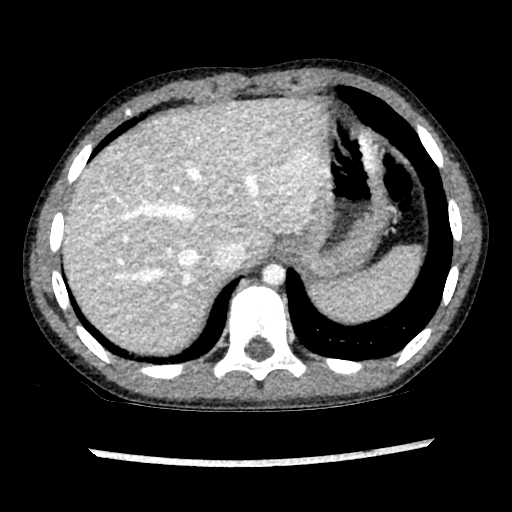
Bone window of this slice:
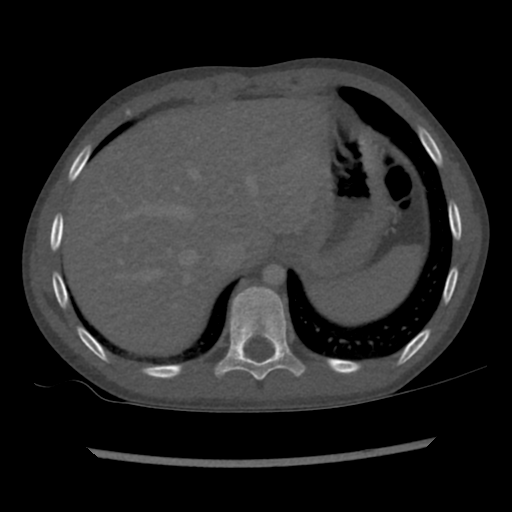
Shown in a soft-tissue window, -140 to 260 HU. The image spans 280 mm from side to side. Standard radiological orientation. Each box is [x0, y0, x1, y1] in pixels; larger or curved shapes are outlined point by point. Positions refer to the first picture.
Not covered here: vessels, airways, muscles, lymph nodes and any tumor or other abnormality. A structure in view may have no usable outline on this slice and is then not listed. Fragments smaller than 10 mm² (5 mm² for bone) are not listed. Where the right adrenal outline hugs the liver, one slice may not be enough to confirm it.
Transverse CT slice, 9-year-old male, contrast-enhanced.
Outlined structures:
| Organ or tissue | Where |
|---|---|
| Spinal canal | [244, 336, 273, 361] |
| Right lung | outline 82,319 104,338 112,347 100,342 98,338 87,329; outline 126,123 131,124 110,141 108,141 102,146 101,145 104,139 109,134; outline 232,283 233,287 229,294 227,306 225,309 225,320 219,336 216,341 206,351 194,357 188,358 186,356 186,352 197,342 205,330 217,298 222,291 |
| Left lung | outline 343,86 378,98 417,135 437,169 451,233 449,268 439,302 427,322 396,351 360,359 318,353 302,342 290,316 286,287 288,273 293,271 297,275 313,309 332,324 356,328 385,318 410,295 426,263 430,251 430,211 426,187 416,166 387,135 364,122 339,95 338,91 |
| Esophagus | [274, 238, 299, 262] |
| Liver | outline 310,97 319,99 323,107 325,174 324,198 312,226 299,236 282,237 276,241 263,263 231,274 211,300 198,334 176,353 161,356 134,353 96,329 74,297 62,259 64,227 74,188 90,162 127,131 167,110 253,99 |
| Spleen | outline 408,244 419,244 423,249 419,270 406,294 384,313 355,324 342,323 323,314 311,300 307,291 309,285 361,272 376,264 394,246 |
| Stomach | outline 327,99 344,105 369,134 387,222 375,251 361,269 321,280 309,275 300,266 298,258 300,239 316,224 326,198 324,101 |
| Large intestine | [378, 149, 416, 213] |
| Skeleton | [49, 213, 64, 251]; outline 55,271 60,275 67,292 68,304 65,308 63,308 59,304 53,291 51,279 52,274; outline 88,144 91,147 85,165 79,175 73,181 70,182 68,179 69,168 75,157; outline 77,326 82,327 103,348 107,354 109,360 108,362 104,361 89,350 80,339 76,330; [141, 365, 182, 378]; outline 251,286 269,288 282,301 287,345 291,353 305,366 305,370 299,376 283,368 271,370 262,379 256,379 244,370 231,370 220,377 214,373 214,368 225,357 230,345 229,321 232,300 239,292 with a hole 257,333 265,337 274,348 274,353 261,362 247,357 243,350 249,339; [326, 359, 361, 374]; outline 425,329 430,330 430,334 426,342 409,359 402,364 397,365 396,364 400,354 404,348 419,333; outline 419,125 431,135 439,148 443,161 441,166 439,166 433,160 423,145 418,133; outline 454,266 457,268 458,277 453,293 449,301 445,304 443,300 444,287 450,270; [448, 200, 462, 240] |
| Outer skin contour | outline 310,58 358,62 394,77 430,112 463,156 484,203 488,242 477,291 461,327 441,353 404,386 387,396 350,405 293,411 190,411 138,405 99,388 70,365 47,340 32,314 24,288 22,260 28,223 38,197 62,154 106,101 146,78 185,68 257,67 |